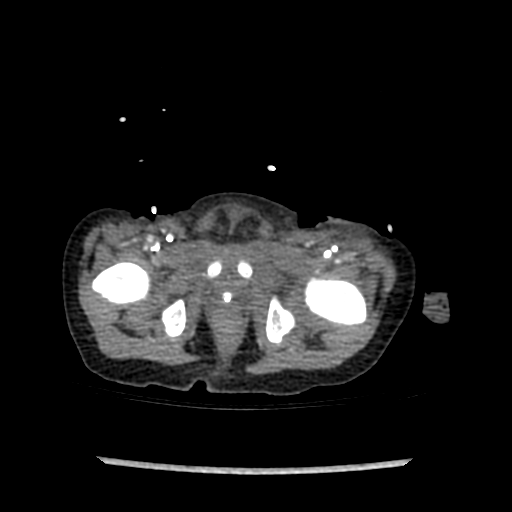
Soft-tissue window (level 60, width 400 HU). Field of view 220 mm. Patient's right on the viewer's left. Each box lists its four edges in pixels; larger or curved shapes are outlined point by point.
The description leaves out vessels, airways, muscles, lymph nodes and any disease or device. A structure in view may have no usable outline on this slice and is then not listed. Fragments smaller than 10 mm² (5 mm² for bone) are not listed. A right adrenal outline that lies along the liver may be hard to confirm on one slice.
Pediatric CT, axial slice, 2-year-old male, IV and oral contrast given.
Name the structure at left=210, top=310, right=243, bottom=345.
Rectum.
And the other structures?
Right proximal femur: left=91, top=261, right=151, bottom=304
Prostate: left=210, top=277, right=244, bottom=307
Left proximal femur: left=303, top=276, right=366, bottom=325
Other bones: left=162, top=300, right=185, bottom=336; left=208, top=262, right=221, bottom=276; left=238, top=262, right=251, bottom=277; left=266, top=299, right=294, bottom=343
Outer skin contour: outline (222, 192) (241, 192) (272, 200) (294, 213) (298, 223) (305, 228) (329, 218) (343, 218) (390, 235) (407, 247) (415, 264) (417, 284) (401, 326) (381, 356) (364, 373) (345, 385) (322, 384) (300, 393) (274, 395) (261, 392) (212, 393) (201, 381) (186, 391) (155, 384) (136, 387) (105, 379) (87, 367) (70, 333) (62, 297) (64, 252) (78, 223) (104, 208) (151, 218) (172, 214) (189, 208) (201, 198)